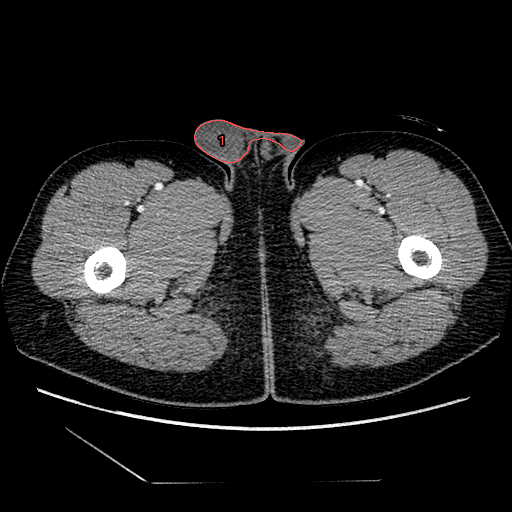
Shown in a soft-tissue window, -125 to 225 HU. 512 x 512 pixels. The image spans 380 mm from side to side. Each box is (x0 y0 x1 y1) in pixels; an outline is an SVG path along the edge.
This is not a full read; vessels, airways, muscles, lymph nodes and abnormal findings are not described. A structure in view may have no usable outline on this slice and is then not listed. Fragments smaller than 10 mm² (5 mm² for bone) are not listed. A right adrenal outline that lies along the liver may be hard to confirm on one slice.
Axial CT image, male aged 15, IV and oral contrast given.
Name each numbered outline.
1: gonad (testis)
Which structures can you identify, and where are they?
- Gonad (testis): outline M211 120H224L251 130L289 134L299 138L301 142L296 149L289 151L269 139H254L249 143L247 152L240 159L234 162L221 161L203 151L194 139L196 129L201 124Z
- Skeleton: outline M103 247L116 248L126 260V270L124 279L118 286L108 292L100 293L91 289L86 283L83 270L86 260L97 250Z; outline M413 235L429 240L440 252L442 259L441 267L435 275L429 278L424 279L409 274L402 267L399 260L397 252L401 241L404 238Z
- Outer skin contour: outline M210 120H226L256 130L290 134L305 144L349 132L396 130L420 134L451 148L477 178L510 236V292L495 339L469 359L406 391L360 403L319 407L287 405L270 399L228 409L167 407L112 393L26 356L12 332L1 292V273L47 178L70 157L100 144L122 140H167L187 144L197 129Z